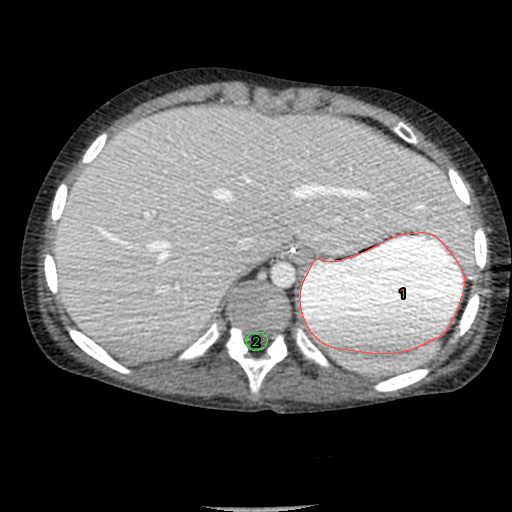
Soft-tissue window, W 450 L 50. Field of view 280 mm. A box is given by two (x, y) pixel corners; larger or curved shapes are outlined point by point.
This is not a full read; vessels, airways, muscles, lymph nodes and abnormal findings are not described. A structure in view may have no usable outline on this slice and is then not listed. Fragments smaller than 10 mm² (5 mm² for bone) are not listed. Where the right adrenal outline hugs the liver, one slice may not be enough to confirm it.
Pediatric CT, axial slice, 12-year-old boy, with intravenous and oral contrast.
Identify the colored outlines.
1: stomach
2: vertebral canal
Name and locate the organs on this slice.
The liver is at outline (200, 104) (268, 114) (315, 112) (340, 115) (422, 156) (444, 175) (461, 204) (471, 234) (475, 259) (473, 275) (467, 274) (444, 240) (422, 229) (394, 233) (336, 258) (289, 243) (246, 269) (236, 279) (210, 325) (185, 348) (163, 359) (145, 362) (123, 361) (111, 356) (74, 323) (62, 300) (55, 261) (56, 233) (62, 210) (87, 166) (125, 129) (158, 112). The vertebral canal is at (245, 332)-(267, 350). The esophagus is at (288, 246)-(296, 254). Stomach at outline (418, 232) (437, 237) (456, 259) (464, 275) (463, 293) (446, 331) (418, 347) (393, 353) (339, 349) (319, 341) (308, 329) (299, 301) (301, 285) (312, 262) (317, 258) (340, 260) (394, 236). Spleen at outline (432, 343) (437, 343) (438, 349) (431, 358) (400, 373) (381, 377) (364, 375) (352, 371) (338, 363) (333, 356) (336, 351) (368, 357) (401, 356). Bone: (44, 256)-(57, 292); (52, 185)-(67, 220); outline (71, 330) (75, 330) (89, 338) (115, 362) (124, 367) (127, 370) (127, 372) (120, 372) (99, 361) (84, 351) (73, 340) (70, 334); (83, 134)-(106, 162); outline (214, 323) (216, 325) (218, 336) (202, 354) (188, 358) (182, 357) (184, 352) (203, 336); outline (233, 328) (240, 331) (243, 342) (247, 348) (247, 351) (243, 355) (245, 358) (254, 360) (269, 359) (270, 356) (267, 350) (279, 336) (282, 338) (285, 345) (286, 354) (265, 374) (256, 391) (252, 390) (250, 386) (250, 379) (245, 370) (239, 362) (229, 354) (227, 343) (231, 337) (231, 330); outline (299, 329) (322, 354) (325, 359) (326, 365) (322, 365) (314, 359) (307, 356) (303, 352) (297, 340) (297, 333); outline (418, 369) (424, 369) (427, 372) (422, 378) (413, 383) (390, 391) (380, 391) (376, 388) (376, 386) (381, 382) (384, 382) (403, 373) (407, 373); (394, 122)-(416, 143); outline (451, 169) (457, 174) (466, 187) (469, 195) (468, 203) (462, 201) (456, 194) (450, 181) (449, 171); outline (474, 295) (478, 297) (479, 301) (477, 311) (468, 329) (462, 334) (460, 334) (460, 322) (462, 316) (469, 300); (473, 229)-(486, 267). Body surface (skin) at outline (199, 67) (233, 68) (289, 80) (393, 91) (438, 114) (468, 142) (491, 180) (510, 228) (511, 242) (510, 299) (489, 359) (474, 378) (444, 393) (348, 409) (311, 413) (228, 411) (183, 405) (127, 391) (71, 373) (43, 353) (26, 318) (20, 261) (28, 216) (44, 177) (73, 132) (106, 101) (148, 78).